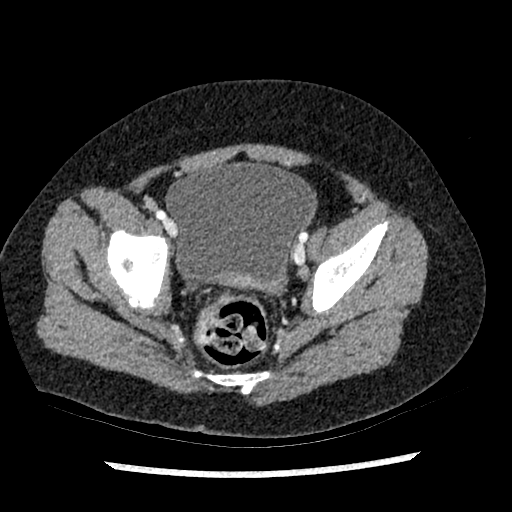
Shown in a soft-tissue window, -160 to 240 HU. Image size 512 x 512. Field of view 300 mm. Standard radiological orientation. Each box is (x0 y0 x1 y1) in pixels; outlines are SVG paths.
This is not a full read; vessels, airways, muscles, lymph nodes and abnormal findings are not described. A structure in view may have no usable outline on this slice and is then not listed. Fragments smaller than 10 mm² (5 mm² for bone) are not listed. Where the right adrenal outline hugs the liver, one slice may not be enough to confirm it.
Axial CT, girl, 6 years old, with intravenous contrast.
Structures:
Urinary bladder: outline M237 161L269 164L298 175L315 192V211L292 237L285 273L280 279L265 282L236 271L222 272L206 282L189 279L179 272L176 264L178 224L166 207V192L178 178Z
Rectum: outline M223 289L255 296L267 311L269 338L265 353L257 363L243 369L217 368L199 353L194 341L193 327L199 309L211 293Z
Uterus and cervix: outline M225 274H237L253 278L261 282L265 288L262 291H257L223 284L211 283L220 276Z
Gonad (ovary): (266 282 286 296)
Bones: outline M120 230L140 237L158 236L163 238L167 245L162 282L159 292L153 299V305L150 307L132 306L128 300L130 296L124 292L110 273L107 250L112 234Z; (194 372 201 377); outline M264 372H267L269 375L266 378L257 381L248 393L242 392L243 386L240 384L224 385L221 383H217L208 377L209 375H243L261 374Z; outline M384 222L387 223L386 230L366 270L331 307L320 312L315 310L312 305V296L314 277L318 267L330 258L348 250L372 228Z
Skin surface: outline M263 78L312 82L352 94L389 116L426 154L473 234L483 263V313L466 352L441 379L396 409L326 433L290 439H239L173 431L109 417L41 389L22 358L1 298V243L59 168L85 143L122 117L151 100L182 88L209 82Z